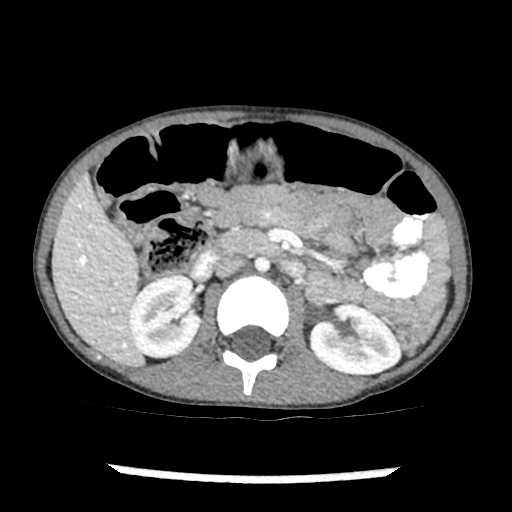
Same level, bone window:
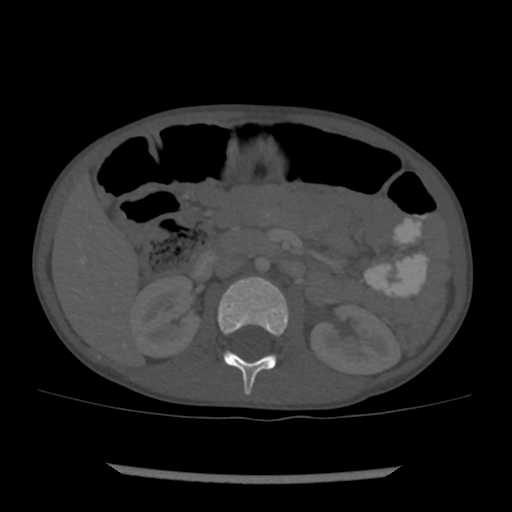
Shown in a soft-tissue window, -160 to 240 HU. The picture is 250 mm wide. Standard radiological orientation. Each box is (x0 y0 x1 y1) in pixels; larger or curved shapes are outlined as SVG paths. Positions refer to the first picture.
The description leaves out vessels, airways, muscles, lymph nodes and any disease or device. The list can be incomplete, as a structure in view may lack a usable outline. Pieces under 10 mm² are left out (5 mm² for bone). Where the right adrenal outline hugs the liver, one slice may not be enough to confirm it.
Pediatric CT, axial slice, 6 y, boy, contrast-enhanced.
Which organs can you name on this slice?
Liver, large intestine, right kidney, duodenum, small intestine, pancreas, spinal canal and left kidney.
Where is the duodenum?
Outline M207 248H215L219 250L220 255L213 264L211 274L206 279L198 282L191 277L190 273L201 252Z; outline M275 250L287 252L298 258L304 263L305 272L300 276L294 277L282 271L268 257L269 254Z.
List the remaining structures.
Liver: outline M84 173L104 213L127 239L137 259V284L127 327L133 347L144 359L140 366L115 361L87 343L66 317L56 294L52 255L58 222L70 194Z
Large intestine: outline M269 118L294 119L358 136L397 152L404 159V165L376 196L323 188H289L276 177L269 181L234 180L227 185L206 184L178 189L175 192L185 205L208 223L213 238L186 272L158 277L144 275L137 247L114 223L116 206L105 207L96 192L94 175L103 155L130 134L170 122L209 120L227 123Z; outline M442 301H444L445 304L441 316L432 334L424 343L419 346L413 354H406L394 330L400 326L420 321Z
Right kidney: outline M169 276H183L191 283L181 309L170 322L176 325L183 317L195 314L199 317V323L192 339L182 351L169 357H151L141 352L132 339L130 313L137 296L147 285Z
Small intestine: outline M407 169L414 170L435 197L448 235L450 265L445 296L424 316L411 322L388 320L363 305L347 300L335 299L327 305L311 302L304 292L307 261L330 259L324 252L328 246L323 241L306 239L284 227L242 224L223 227L196 196L200 188L208 186L220 190L275 186L377 198Z
Pancreas: outline M243 229L258 230L272 241L275 247L267 252H230L220 248L218 244V238L221 235L226 232Z
Spinal canal: outline M246 326H256L262 329L269 338L268 351L260 357L252 360L241 357L235 351L232 345L234 335Z
Left kidney: outline M343 305L361 308L388 327L396 338L401 352L399 360L394 365L375 373L358 375L336 371L320 360L312 348L310 337L312 329L318 323L324 321L332 323L343 339L349 336L360 339L349 317L344 313H335L334 308Z
Bones: (95 353 101 359); outline M250 276H257L269 281L278 288L285 298L288 322L279 335L270 333L260 325L249 323L227 334L220 329L217 316L222 295L234 282Z; outline M226 351L234 353L247 362H254L266 355L273 354L276 357V363L271 369H263L256 374L254 382L251 387V391L249 394H246L244 392L242 372L238 368L228 365L223 360V354Z
Skin surface: outline M219 105L312 110L352 118L406 146L445 180L459 204L467 229L472 267L471 292L456 332L441 352L417 374L387 391L333 409L282 411L185 405L150 397L104 377L82 362L62 341L44 311L33 273L38 222L55 181L73 158L102 138L159 114Z